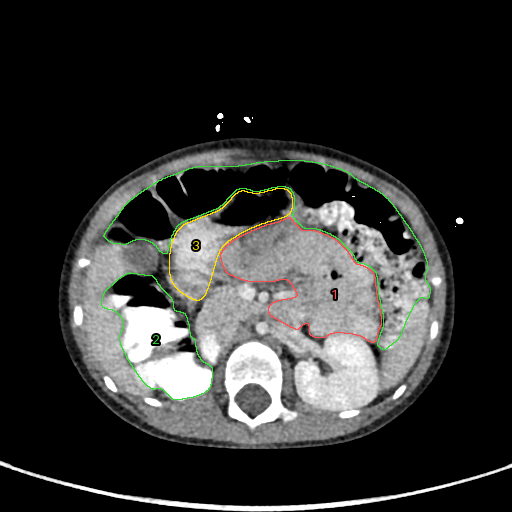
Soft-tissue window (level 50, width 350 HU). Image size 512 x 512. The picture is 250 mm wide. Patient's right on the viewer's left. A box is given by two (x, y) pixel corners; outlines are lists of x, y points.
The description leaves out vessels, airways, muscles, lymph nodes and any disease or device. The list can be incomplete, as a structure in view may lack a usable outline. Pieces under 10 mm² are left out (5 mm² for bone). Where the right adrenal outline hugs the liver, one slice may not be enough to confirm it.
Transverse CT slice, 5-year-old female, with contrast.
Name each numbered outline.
1: small intestine
2: large intestine
3: stomach
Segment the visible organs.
Liver: outline (99, 245) (121, 248) (119, 258) (126, 268) (102, 291) (99, 304) (102, 309) (113, 312) (120, 319) (121, 327) (117, 336) (119, 347) (137, 378) (150, 391) (147, 395) (123, 391) (98, 359) (88, 338) (86, 282) (90, 262)
Large intestine: outline (129, 272) (152, 275) (171, 297) (174, 309) (185, 313) (197, 353) (212, 367) (211, 384) (204, 393) (172, 399) (162, 389) (147, 386) (130, 364) (119, 341) (122, 319) (115, 311) (101, 305) (104, 291); outline (278, 160) (312, 161) (347, 171) (388, 198) (419, 242) (428, 266) (425, 279) (430, 287) (429, 297) (421, 297) (415, 303) (400, 336) (386, 349) (377, 345) (383, 314) (376, 273) (356, 261) (334, 236) (319, 229) (302, 227) (292, 215) (294, 196) (287, 187) (260, 191) (237, 189) (218, 208) (179, 224) (171, 236) (167, 253) (162, 253) (144, 239) (120, 244) (112, 243) (103, 236) (130, 199) (162, 178) (196, 166) (237, 166)
Gallbladder: outline (136, 241) (145, 241) (150, 243) (157, 252) (157, 266) (150, 272) (138, 271) (127, 265) (122, 260) (122, 249) (125, 246)
Stomach: outline (275, 188) (284, 188) (291, 193) (290, 213) (252, 227) (229, 240) (219, 251) (208, 288) (201, 299) (195, 300) (180, 292) (169, 274) (169, 253) (176, 231) (183, 224) (218, 210) (238, 191) (258, 193)
Pancreas: outline (230, 288) (235, 289) (237, 293) (247, 301) (247, 307) (235, 311) (218, 329) (211, 332) (197, 333) (195, 330) (195, 324) (198, 314) (204, 303) (216, 292)
Duodenum: outline (213, 333) (216, 333) (219, 336) (221, 342) (221, 352) (218, 360) (214, 364) (208, 362) (200, 355) (198, 351) (196, 337) (198, 334)
Small intestine: outline (288, 217) (302, 230) (315, 230) (334, 238) (357, 264) (373, 272) (381, 315) (381, 325) (374, 342) (343, 332) (314, 337) (309, 334) (307, 323) (298, 329) (290, 327) (268, 312) (272, 302) (297, 294) (286, 279) (247, 281) (225, 271) (220, 253) (227, 244) (251, 230)
Spinal canal: outline (250, 384) (255, 384) (261, 387) (269, 394) (270, 397) (269, 404) (267, 407) (256, 415) (251, 415) (245, 412) (240, 407) (237, 401) (239, 391) (243, 387)
Left kidney: outline (338, 334) (360, 338) (370, 350) (377, 370) (378, 392) (375, 397) (367, 404) (349, 410) (311, 405) (298, 394) (295, 385) (295, 367) (301, 360) (312, 362) (322, 374) (330, 374) (343, 368) (342, 363) (328, 355) (324, 348) (326, 340)
Spleen: outline (421, 300) (425, 300) (429, 306) (423, 343) (407, 372) (396, 383) (388, 388) (382, 389) (380, 387) (379, 376) (384, 354) (402, 337) (412, 312)
Bones: (74, 308)-(81, 323); (106, 378)-(115, 389); (148, 399)-(157, 405); outline (249, 342) (258, 342) (266, 346) (277, 357) (281, 372) (279, 398) (282, 406) (293, 414) (292, 417) (287, 418) (281, 413) (271, 421) (251, 426) (230, 415) (230, 395) (226, 387) (227, 364) (234, 351) with a hole (249, 382) (261, 385) (272, 398) (268, 408) (253, 419) (249, 418) (233, 400) (235, 393); (342, 410)-(356, 417); (430, 324)-(437, 336)
Skin surface: outline (241, 136) (310, 142) (375, 165) (400, 181) (418, 198) (447, 246) (453, 268) (454, 317) (445, 357) (431, 382) (408, 408) (361, 438) (320, 447) (283, 448) (230, 448) (165, 441) (134, 427) (110, 410) (83, 380) (64, 344) (58, 316) (60, 271) (70, 239) (95, 201) (119, 179) (168, 152) (207, 140)